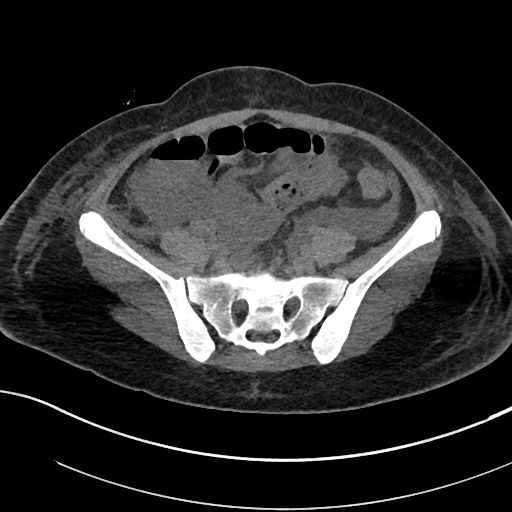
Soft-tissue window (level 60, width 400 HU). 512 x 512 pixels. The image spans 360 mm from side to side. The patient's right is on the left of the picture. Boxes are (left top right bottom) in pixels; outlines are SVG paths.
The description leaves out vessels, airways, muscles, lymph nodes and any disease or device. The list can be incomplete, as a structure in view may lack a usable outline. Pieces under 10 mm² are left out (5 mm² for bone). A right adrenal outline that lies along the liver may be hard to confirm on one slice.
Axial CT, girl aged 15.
Anatomy:
Large bowel: outline M190 133L201 134L206 144V158L200 176L193 184L173 195H166L154 190L149 185L146 174V160L151 150L162 142Z; (358 158 387 200). Small bowel at outline M254 121L331 134L340 141L339 163L349 171V177L331 196L315 199L289 213L269 237L255 247L233 251L228 257L233 268L230 272L209 275L205 266L211 250L204 241L187 231L191 224L212 213L204 188L206 136L222 126Z with a hole M266 153L275 155L269 166L282 173L269 183L247 191L237 178L261 171L265 161L261 159L250 168H240L239 162L247 154Z with a hole M223 163H229L231 167L214 184L213 175Z. Bone at outline M89 212L98 214L122 241L153 266L174 279H183L187 300L213 342L214 348L205 360L195 359L186 349L172 307L160 283L145 270L95 243L81 231L80 217Z; outline M431 210L439 217V233L433 240L402 256L369 285L346 338L336 356L328 362H320L314 354L312 342L336 305L328 304L321 318L302 339L286 341L260 354L253 348L235 344L221 336L204 315V305L189 297L188 277L213 278L231 273L246 278L268 274L286 282L299 277L346 281L341 301L348 286L377 263L420 215Z with a hole M294 296L299 299L300 307L292 318L285 321L283 306Z with a hole M237 299H244L248 304V313L239 325L231 317V305Z with a hole M249 329H277L280 335L272 343L252 342L245 336Z. Body surface (skin) at outline M230 66H263L306 82H339L370 90L424 124L481 179L511 218L509 349L484 367L442 387L361 409L335 413H238L192 407L127 389L1 334V214L38 171L83 132L131 106L159 102L201 74Z.